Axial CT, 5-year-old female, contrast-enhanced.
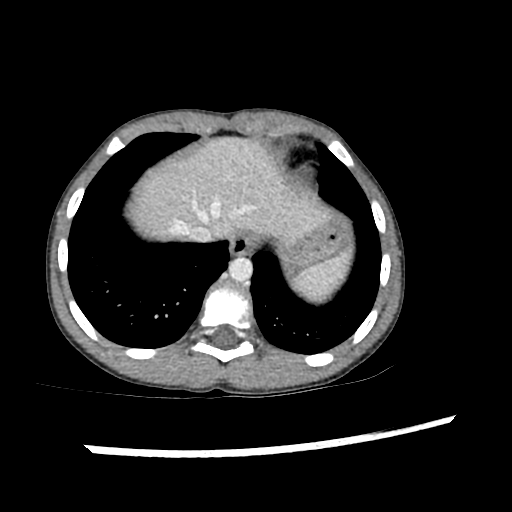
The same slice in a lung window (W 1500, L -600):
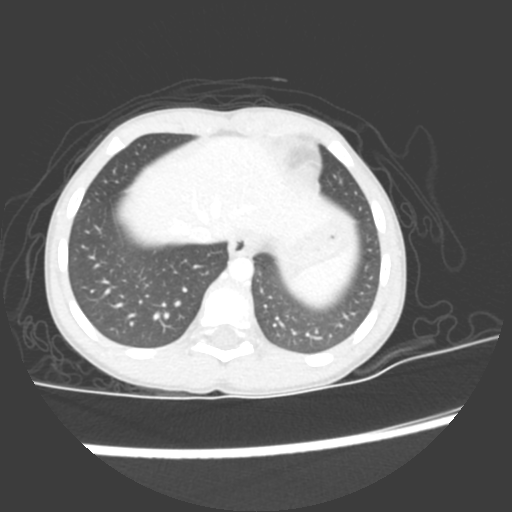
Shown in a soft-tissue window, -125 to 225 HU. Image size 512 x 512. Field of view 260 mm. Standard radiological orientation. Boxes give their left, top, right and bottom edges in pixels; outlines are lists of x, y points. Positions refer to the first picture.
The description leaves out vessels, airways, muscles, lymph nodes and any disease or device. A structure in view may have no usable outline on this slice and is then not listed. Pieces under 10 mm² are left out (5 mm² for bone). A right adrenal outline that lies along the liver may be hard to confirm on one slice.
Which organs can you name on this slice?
Spinal canal, right lung, left lung, esophagus, liver, spleen and stomach.
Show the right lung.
Outline (156, 132) (187, 134) (194, 138) (141, 171) (125, 190) (117, 210) (119, 220) (129, 235) (144, 246) (225, 242) (228, 259) (227, 266) (205, 290) (197, 314) (179, 337) (158, 347) (133, 347) (103, 335) (80, 308) (68, 276) (68, 239) (86, 189) (102, 167) (139, 136).
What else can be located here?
Spinal canal: left=210, top=325, right=239, bottom=348
Left lung: outline (319, 145) (323, 145) (350, 172) (367, 199) (379, 239) (379, 283) (371, 308) (348, 337) (323, 351) (300, 353) (279, 347) (264, 336) (254, 315) (250, 288) (254, 273) (253, 256) (259, 252) (274, 256) (288, 290) (314, 308) (332, 303) (350, 280) (358, 255) (355, 222) (320, 193)
Esophagus: left=229, top=232, right=260, bottom=256
Liver: outline (234, 136) (252, 136) (264, 142) (276, 159) (312, 190) (331, 215) (288, 245) (271, 235) (252, 230) (209, 240) (161, 241) (145, 236) (135, 227) (127, 212) (128, 202) (137, 181) (149, 168) (200, 140)
Spleen: outline (350, 246) (351, 256) (345, 274) (339, 284) (326, 297) (320, 300) (315, 300) (301, 293) (293, 286) (292, 280) (297, 274) (320, 262) (336, 257)
Stomach: outline (335, 214) (344, 216) (349, 223) (351, 229) (349, 244) (335, 256) (316, 262) (291, 275) (286, 264) (283, 249) (298, 237) (326, 222)
Bones: left=58, top=239, right=67, bottom=270; left=67, top=188, right=83, bottom=217; left=70, top=301, right=96, bottom=339; left=107, top=137, right=123, bottom=153; left=126, top=349, right=154, bottom=359; outline (246, 341) (251, 344) (253, 350) (250, 353) (234, 357) (227, 361) (222, 361) (211, 354) (193, 349) (193, 347) (198, 342) (201, 342) (221, 350) (229, 350) (238, 348) (243, 342); left=201, top=291, right=249, bottom=327; left=305, top=353, right=332, bottom=366; left=328, top=141, right=352, bottom=165; left=354, top=310, right=376, bottom=343; left=372, top=202, right=385, bottom=231; left=380, top=254, right=390, bottom=284
Skin surface: outline (249, 108) (284, 110) (321, 122) (342, 139) (378, 184) (395, 217) (403, 248) (404, 291) (397, 319) (384, 341) (361, 364) (333, 383) (308, 391) (243, 397) (211, 391) (166, 391) (119, 379) (81, 354) (64, 336) (52, 313) (46, 282) (46, 250) (56, 207) (84, 164) (124, 124) (166, 110) (225, 112)